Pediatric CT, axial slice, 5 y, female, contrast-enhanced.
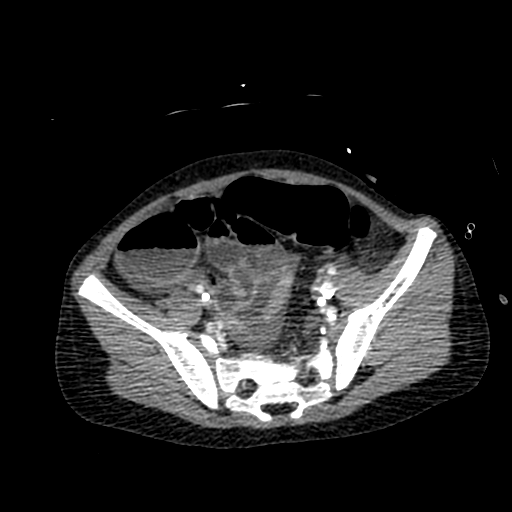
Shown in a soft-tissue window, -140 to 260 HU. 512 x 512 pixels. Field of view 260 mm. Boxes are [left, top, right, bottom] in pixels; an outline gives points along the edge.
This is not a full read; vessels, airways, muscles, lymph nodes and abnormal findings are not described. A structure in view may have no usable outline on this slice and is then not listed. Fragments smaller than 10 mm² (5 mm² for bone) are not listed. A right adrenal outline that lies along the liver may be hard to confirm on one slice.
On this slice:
The large intestine is at outline 200,195 211,199 212,219 199,243 195,265 170,282 152,288 140,286 123,275 112,259 120,236 140,220 175,202; outline 248,175 291,184 337,186 370,211 372,229 362,242 344,251 322,252 298,246 225,203 223,188. The small intestine is at outline 215,196 220,197 228,209 271,232 294,258 293,277 285,300 273,315 260,323 231,323 209,291 214,282 214,270 206,260 204,247 215,219. Bones: outline 91,275 128,311 146,323 163,332 187,334 186,339 210,367 217,388 217,407 208,406 193,393 180,378 178,371 157,340 78,293 84,280; [199, 335, 218, 353]; outline 218,358 270,361 273,364 292,366 296,372 291,382 305,389 323,382 329,386 331,395 305,407 297,418 291,416 299,405 296,401 262,403 259,406 261,411 271,418 263,421 252,413 235,410 226,405 226,401 232,395 242,400 250,398 258,389 259,384 252,378 246,377 237,382 232,392 225,392 220,387 215,367; [313, 350, 332, 379]; outline 423,227 432,230 435,237 421,267 411,284 380,320 369,343 370,348 366,350 352,378 345,387 337,389 335,386 338,362 336,346 347,325 348,316 355,309 373,303 389,287 405,263 418,230. Skin surface at outline 250,150 294,150 326,160 365,178 401,208 432,216 455,237 473,275 489,330 487,361 470,389 418,415 376,431 336,439 239,449 181,445 106,427 81,417 68,404 58,383 54,348 64,281 74,255 141,192 171,172 210,156.